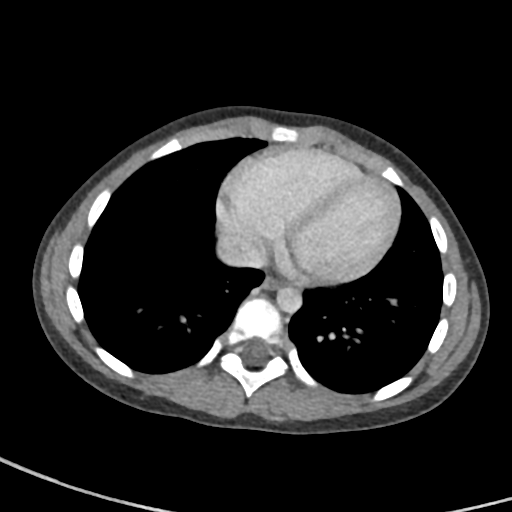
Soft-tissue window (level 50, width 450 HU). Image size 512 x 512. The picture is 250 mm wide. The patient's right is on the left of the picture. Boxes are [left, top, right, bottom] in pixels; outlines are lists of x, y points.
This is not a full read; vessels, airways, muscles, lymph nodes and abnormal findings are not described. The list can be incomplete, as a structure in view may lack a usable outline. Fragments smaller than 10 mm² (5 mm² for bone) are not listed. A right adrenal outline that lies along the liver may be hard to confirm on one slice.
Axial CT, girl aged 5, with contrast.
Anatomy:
| Structure | Location |
|---|---|
| Right lung | outline 233,138 260,140 264,144 238,159 217,186 211,232 213,257 226,268 258,270 263,278 238,303 229,324 196,361 162,373 135,369 103,347 86,320 78,292 84,249 114,193 141,168 197,144 with a hole 181,311 192,327 190,336 183,325 173,324 |
| Heart | outline 286,145 316,148 344,158 381,178 397,194 399,219 393,236 381,257 361,275 332,284 303,285 244,255 222,232 217,216 217,197 228,174 245,158 267,148 |
| Spinal canal | outline 252,340 256,340 263,343 267,349 267,356 262,363 251,364 247,362 244,358 244,346 246,343 |
| Esophagus | [263, 276, 282, 289] |
| Left lung | outline 401,191 421,211 439,254 439,316 423,352 400,377 370,391 339,391 319,381 302,364 298,347 290,338 290,321 303,308 306,293 333,292 343,288 368,275 383,260 400,231 with a hole 387,295 398,297 401,307 388,306 382,299 with a hole 343,325 352,334 356,325 366,331 359,337 362,344 353,343 348,353 345,352 348,342 338,335 with a hole 332,329 338,334 333,342 319,344 315,340 319,333 |
| Bones | [66, 287, 82, 321]; [69, 245, 82, 276]; [88, 191, 109, 225]; [96, 348, 131, 376]; [152, 139, 181, 157]; [200, 340, 220, 365]; outline 229,353 235,354 241,360 241,365 243,368 248,372 257,373 262,371 268,363 276,357 281,358 287,366 282,374 264,382 248,396 240,381 225,370 221,365 222,357; outline 255,299 262,299 266,301 277,312 279,316 279,328 276,332 269,335 271,339 276,339 277,341 270,342 258,335 253,335 231,343 229,336 234,330 234,325 239,310 247,302; [272, 128, 296, 140]; outline 293,349 295,350 299,363 314,382 312,385 306,383 296,374 289,357 289,353; [374, 377, 411, 400]; [382, 167, 401, 184]; [429, 319, 447, 352]; [430, 217, 447, 252]; [443, 274, 456, 305] |
| Skin surface | outline 235,105 317,114 359,126 404,153 444,197 483,271 489,318 477,359 462,382 440,404 406,421 355,431 294,434 216,427 122,403 82,379 55,351 40,324 32,288 38,247 54,216 96,170 142,136 194,112 |